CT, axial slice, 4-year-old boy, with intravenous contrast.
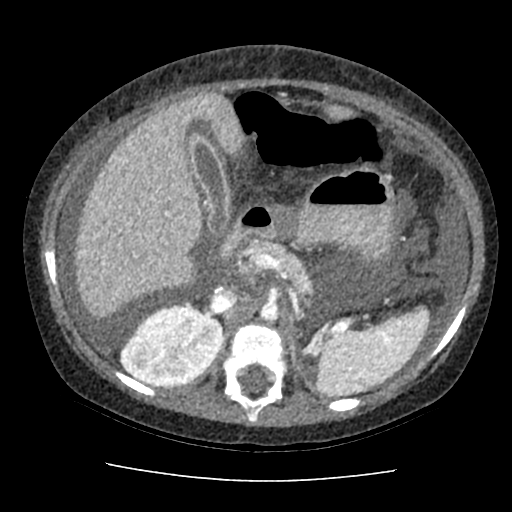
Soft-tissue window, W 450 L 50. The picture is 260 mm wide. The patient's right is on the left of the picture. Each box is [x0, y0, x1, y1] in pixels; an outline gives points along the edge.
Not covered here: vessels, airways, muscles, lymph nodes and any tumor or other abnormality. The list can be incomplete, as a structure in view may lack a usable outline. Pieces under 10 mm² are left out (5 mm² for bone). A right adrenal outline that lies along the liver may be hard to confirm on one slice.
On this slice:
The liver is at outline 209,92 218,92 228,101 241,128 243,144 237,155 230,155 222,147 212,125 202,117 193,118 185,128 185,155 202,214 201,231 190,254 195,268 194,279 180,287 138,297 103,320 94,319 79,297 74,273 78,221 94,179 110,152 140,123 169,104; [322, 103, 356, 119]. Right kidney: outline 173,305 191,306 214,318 221,326 223,340 212,362 192,381 176,386 152,385 125,370 120,361 120,350 143,320. Gallbladder at outline 193,133 201,134 211,144 225,170 229,185 230,207 227,225 224,232 216,238 208,231 206,195 190,162 189,139. Duodenum at outline 255,199 266,199 273,204 275,228 279,238 252,240 244,245 232,257 223,259 219,255 220,247 228,235 242,205. Large intestine at outline 247,89 268,91 294,110 315,112 332,121 367,116 382,132 388,154 387,164 379,167 358,163 306,170 263,164 245,136 230,101 236,93. Pancreas: outline 259,240 278,242 286,246 303,263 313,287 313,300 309,309 303,309 301,307 288,273 271,255 262,252 255,258 254,262 259,268 259,271 254,275 242,275 236,271 234,263 238,253 250,242. Spinal canal: [243, 370, 265, 393]. Stomach: outline 355,166 369,166 380,171 395,191 397,231 392,245 381,259 374,263 333,247 296,248 286,243 278,230 276,205 293,203 320,178. The spleen is at outline 421,304 429,310 427,329 414,353 395,374 370,389 350,395 325,395 316,391 316,368 322,346 327,340 348,330 372,328. The bones are at [45, 251, 55, 283]; [116, 372, 153, 395]; outline 250,325 263,326 277,333 282,349 280,359 284,366 281,377 281,397 264,405 257,412 254,420 250,420 249,411 245,407 225,392 227,375 224,363 232,355 232,345 236,333 240,328 with a hole 256,361 268,367 275,374 275,382 265,397 252,401 240,393 240,386 235,377 241,367; [329, 399, 358, 411]; outline 462,308 465,309 457,329 450,339 433,355 433,352. Skin surface at outline 257,44 297,46 346,58 377,70 414,92 440,113 467,143 486,178 495,209 497,264 489,310 473,352 455,383 441,398 410,415 334,441 275,447 212,443 157,431 107,411 74,392 54,367 40,335 28,292 23,256 28,198 41,166 68,128 101,99 151,70 202,52.